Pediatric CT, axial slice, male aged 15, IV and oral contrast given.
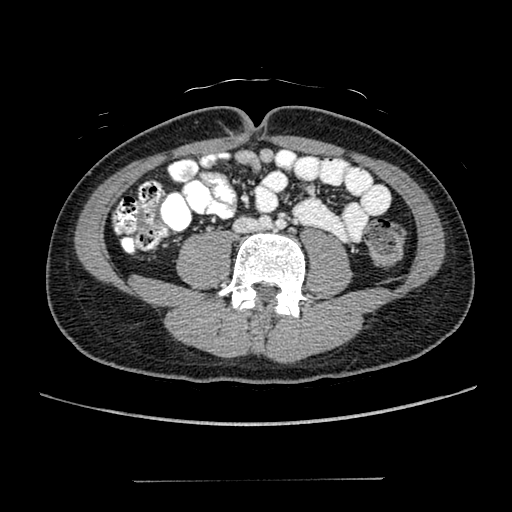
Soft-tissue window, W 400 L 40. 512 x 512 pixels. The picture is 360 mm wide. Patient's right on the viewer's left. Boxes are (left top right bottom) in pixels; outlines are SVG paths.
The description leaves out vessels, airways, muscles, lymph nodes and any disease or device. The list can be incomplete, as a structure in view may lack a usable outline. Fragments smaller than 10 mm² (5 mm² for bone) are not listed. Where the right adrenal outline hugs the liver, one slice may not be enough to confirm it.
On this slice:
Small bowel at outline M261 148H269L276 153L289 150L299 157L332 156L353 167L363 168L375 183L389 190V203L384 211L368 218L358 243H344L324 229L301 224L293 215L296 204L310 196L297 184L300 179L293 170H285L289 183L278 193L277 207L266 213H257L254 188L275 167V163H266L260 172L253 174L246 165L229 159L212 169L225 173L235 189L237 205L231 217L222 219L216 215L192 213L187 225L177 231L158 218L166 193L180 190L183 186L168 170L171 160L177 157L197 160L203 154L243 149L258 153Z. The large bowel is at outline M147 179H155L163 187L162 199L153 215L171 233L148 252L125 251L120 246L118 233L112 224V212L124 195L127 193L134 194L139 184Z; (364 217 407 266). Bone at outline M255 234L284 236L296 243L302 253L304 271L300 292L303 298L298 302L299 310L296 316L277 311V296L281 288L275 282L261 280L251 285L255 291L251 307H235L231 292L221 294L233 279L240 247Z. Body surface (skin) at outline M212 106L237 108L254 120L283 106L320 108L368 124L415 155L452 199L469 240L473 259V295L459 326L435 348L410 361L349 377L306 383L256 385L233 381L192 383L162 379L109 367L77 350L56 324L46 293L48 249L62 206L81 178L121 143L175 116Z.